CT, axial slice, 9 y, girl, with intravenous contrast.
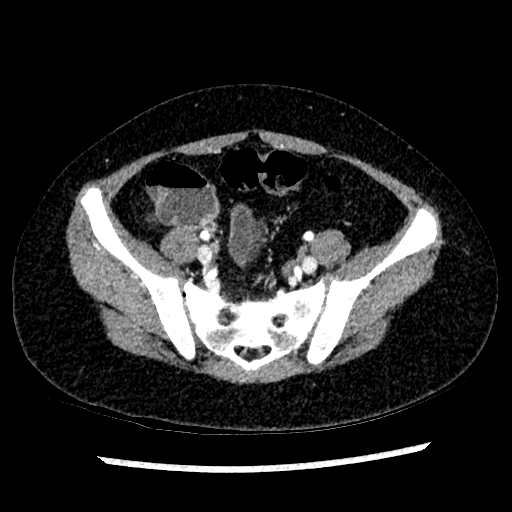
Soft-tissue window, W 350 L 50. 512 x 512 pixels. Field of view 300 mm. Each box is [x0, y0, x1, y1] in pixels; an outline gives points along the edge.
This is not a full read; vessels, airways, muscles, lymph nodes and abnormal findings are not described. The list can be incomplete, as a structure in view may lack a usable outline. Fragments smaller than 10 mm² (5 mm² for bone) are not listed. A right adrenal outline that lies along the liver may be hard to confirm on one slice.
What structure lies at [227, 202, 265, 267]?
Small bowel.
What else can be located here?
- Large bowel: outline 158,159 185,163 200,173 211,184 217,195 218,214 194,230 160,223 150,225 145,215 154,210 154,204 144,187 144,179; outline 243,146 250,146 260,154 282,148 305,158 308,172 300,187 297,190 291,189 284,195 273,195 262,187 243,191 232,189 219,175 218,165 225,152; [321, 173, 343, 197]; area 27.5 cm²
- Gonad: [281, 260, 295, 277]
- Bone: outline 90,188 99,190 112,227 130,255 153,274 163,278 175,278 178,281 183,309 194,343 192,357 184,356 168,336 151,294 141,278 98,241 81,202; outline 188,281 202,290 216,293 226,304 215,316 224,327 229,327 239,317 231,309 233,305 266,303 320,281 325,295 317,317 297,347 255,369 246,370 227,356 212,351 196,333 196,325 185,303 186,292 183,288 with a hole 277,313 288,316 284,326 278,329 270,321 with a hole 238,344 251,347 267,344 272,350 267,356 248,363 233,352 233,347; outline 420,209 427,211 436,223 434,240 376,274 356,296 341,335 330,352 317,363 309,361 308,351 311,340 325,309 332,280 351,281 368,274 393,251
- Body surface (skin): outline 229,84 292,86 345,102 415,148 460,192 477,218 493,254 497,273 497,305 483,347 456,380 415,405 377,419 308,432 245,433 172,425 88,405 60,391 30,362 14,324 12,273 22,234 51,184 86,149 141,112 181,94